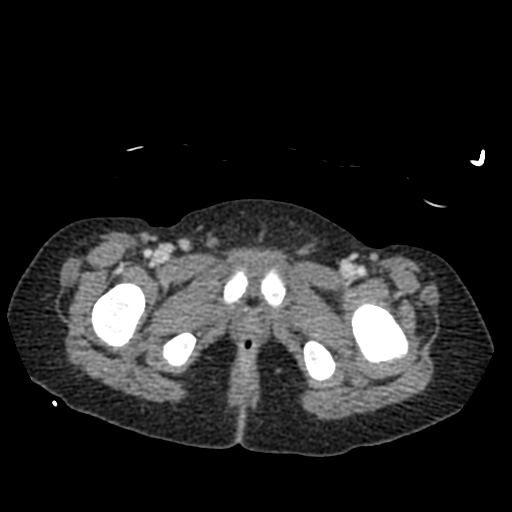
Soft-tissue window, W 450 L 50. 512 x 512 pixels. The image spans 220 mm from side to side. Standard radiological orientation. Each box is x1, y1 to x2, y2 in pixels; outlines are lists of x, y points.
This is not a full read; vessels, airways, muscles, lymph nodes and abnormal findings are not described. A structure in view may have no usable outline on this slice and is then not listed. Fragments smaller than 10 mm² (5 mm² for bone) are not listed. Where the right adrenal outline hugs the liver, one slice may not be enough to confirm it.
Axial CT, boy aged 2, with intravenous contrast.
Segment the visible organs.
Rectum at x1=236 y1=335 x2=259 y2=356. Prostate gland at x1=233 y1=309 x2=266 y2=334; area 1.3 cm². The upper right femur is at outline [121, 283, 130, 283, 137, 286, 143, 292, 145, 306, 129, 340, 120, 346, 111, 346, 94, 331, 91, 312, 94, 304, 102, 295]; area 4.7 cm². Upper left femur at x1=351 y1=303 x2=407 y2=363; area 4.6 cm². Remaining bones: x1=163 y1=332 x2=195 y2=366; x1=224 y1=271 x2=247 y2=302; x1=261 y1=271 x2=285 y2=306; x1=304 y1=341 x2=335 y2=380. The body surface (skin) is at outline [237, 199, 270, 199, 302, 206, 336, 223, 372, 249, 389, 245, 412, 246, 444, 260, 469, 291, 490, 338, 487, 362, 462, 405, 445, 419, 398, 439, 336, 455, 310, 456, 242, 448, 203, 448, 149, 437, 74, 409, 34, 379, 14, 338, 9, 306, 22, 274, 51, 236, 69, 224, 95, 217, 130, 217, 158, 227, 170, 227, 196, 210].